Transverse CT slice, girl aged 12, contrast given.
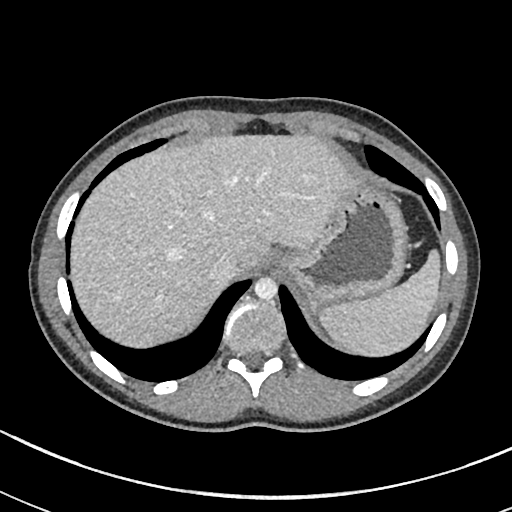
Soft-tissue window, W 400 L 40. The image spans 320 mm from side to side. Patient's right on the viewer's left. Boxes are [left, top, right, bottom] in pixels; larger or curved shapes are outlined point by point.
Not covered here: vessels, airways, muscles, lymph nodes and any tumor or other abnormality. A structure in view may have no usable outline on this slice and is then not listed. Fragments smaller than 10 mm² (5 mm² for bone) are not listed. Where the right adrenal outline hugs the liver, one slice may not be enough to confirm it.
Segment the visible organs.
Spinal canal: [242, 350, 264, 368]
Right lung: outline 246,281 246,289 235,300 223,320 221,336 213,354 194,371 162,381 135,377 109,361 82,330 74,308 76,305 90,326 106,340 123,348 148,350 192,335 206,319 216,301 231,286; outline 155,141 160,141 161,143 148,151 144,151 140,155 136,155 120,163 100,179 97,178 99,174 117,156 129,150 133,150 139,146 149,144
Left lung: outline 281,287 291,295 313,335 326,346 342,354 360,358 387,358 407,350 420,339 421,343 404,361 378,375 362,379 341,379 327,375 308,364 290,340 282,312; outline 368,146 376,148 380,152 392,158 423,185 427,195 435,203 437,208 436,218 432,214 430,208 424,200 424,196 421,193 405,185 401,185 389,179 385,175 377,173 370,166 366,158 365,151 366,147
Esophagus: [264, 246, 292, 268]
Liver: outline 244,135 319,138 361,182 346,193 310,243 301,247 273,244 257,266 225,282 195,323 177,337 136,348 118,343 100,332 81,310 70,276 72,235 88,196 114,170 150,152 200,140
Spleen: outline 432,248 438,252 440,260 437,296 424,328 407,346 386,355 367,355 343,347 324,330 318,318 321,309 374,296 397,286 423,265
Stomach: outline 364,185 387,193 401,212 407,240 403,273 394,284 375,293 312,306 290,277 288,268 298,250 309,247 319,238 348,195
Bones: outline 76,193 78,195 77,203 65,233 60,238 57,234 57,223 61,209 68,198; [57, 277, 70, 313]; outline 91,352 99,354 110,363 118,371 124,381 123,383 115,380 104,373 94,363 90,354; [154, 381, 177, 394]; outline 247,304 253,305 255,307 247,309 239,315 234,320 230,328 229,334 226,334 226,328 232,314 237,309; outline 276,357 279,358 282,362 281,368 269,374 264,379 259,386 258,394 256,396 252,394 252,388 249,382 241,374 231,370 228,367 229,361 231,359 237,359 245,366 248,372 257,373 263,370 264,364 268,360; [353, 377, 387, 395]; outline 441,314 445,315 445,324 443,329 433,345 426,351 425,348 428,335 434,322; outline 427,178 436,183 441,190 446,202 445,209 443,210 439,208 428,191 426,186; [446, 241, 457, 273]
Skin surface: outline 193,96 312,96 355,104 395,125 448,177 475,229 480,261 479,283 471,321 459,350 445,371 423,392 382,415 340,429 298,432 246,427 214,433 190,431 140,417 108,401 80,380 56,354 36,319 28,285 32,237 48,198 72,166 118,125 157,104